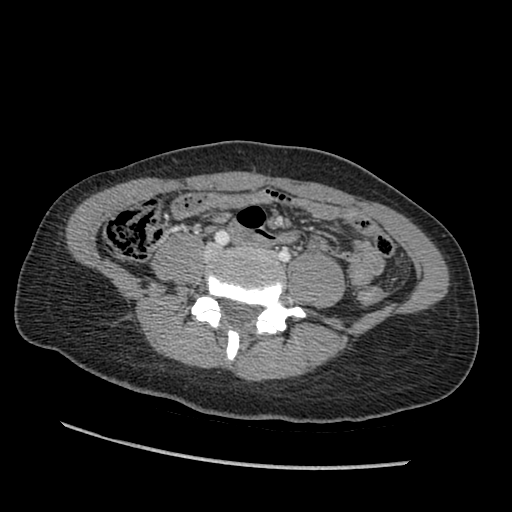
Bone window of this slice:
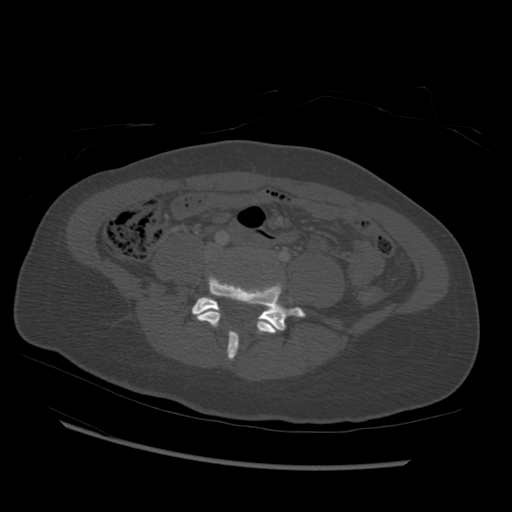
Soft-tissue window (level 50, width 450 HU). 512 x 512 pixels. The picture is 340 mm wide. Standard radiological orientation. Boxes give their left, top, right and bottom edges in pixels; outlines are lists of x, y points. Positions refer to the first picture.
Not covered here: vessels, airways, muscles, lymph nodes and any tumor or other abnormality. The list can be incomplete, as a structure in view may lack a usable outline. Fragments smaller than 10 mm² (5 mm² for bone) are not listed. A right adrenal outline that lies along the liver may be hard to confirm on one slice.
CT, axial slice, female aged 16, with intravenous contrast.
Structures:
Small intestine: outline (266, 186) (300, 199) (336, 204) (342, 209) (337, 217) (323, 220) (311, 216) (304, 209) (267, 202) (264, 204) (267, 229) (273, 234) (300, 230) (301, 236) (290, 243) (263, 247) (232, 243) (227, 235) (229, 219) (223, 223) (211, 222) (199, 215) (177, 219) (169, 209) (169, 203) (186, 192) (244, 194); outline (311, 234) (324, 238) (336, 254) (341, 254) (345, 251) (352, 252) (354, 250) (353, 241) (363, 240) (367, 242) (385, 261) (385, 266) (378, 275) (373, 276) (370, 282) (364, 285) (356, 286) (350, 280) (348, 269) (349, 260) (341, 255) (336, 255) (309, 247) (306, 244) (307, 239)
Large intestine: outline (154, 196) (160, 196) (162, 199) (161, 218) (166, 231) (165, 239) (145, 263) (129, 264) (119, 261) (106, 248) (103, 237) (105, 222) (117, 213); outline (346, 207) (353, 207) (363, 212) (372, 219) (392, 239) (395, 244) (395, 249) (388, 258) (384, 257) (377, 251) (374, 244) (374, 239) (371, 235) (367, 235) (360, 232) (344, 220) (342, 217) (342, 210); left=356, top=284, right=386, bottom=305
Bones: left=191, top=297, right=220, bottom=327; outline (210, 276) (213, 276) (221, 282) (231, 283) (246, 289) (262, 289) (265, 286) (274, 285) (278, 282) (281, 285) (281, 292) (278, 298) (280, 304) (286, 309) (298, 307) (305, 315) (303, 317) (288, 315) (284, 320) (285, 328) (283, 330) (277, 330) (275, 333) (259, 333) (256, 326) (257, 318) (266, 307) (261, 304) (251, 304) (229, 297) (211, 294) (208, 284) (208, 278); left=226, top=330, right=239, bottom=359
Skin surface: outline (225, 140) (300, 146) (335, 154) (374, 174) (445, 227) (461, 249) (469, 268) (479, 321) (475, 358) (465, 378) (451, 393) (422, 407) (367, 421) (299, 424) (269, 419) (229, 419) (199, 413) (169, 399) (137, 393) (106, 381) (22, 336) (14, 316) (20, 270) (40, 222) (65, 191) (94, 174) (164, 152)